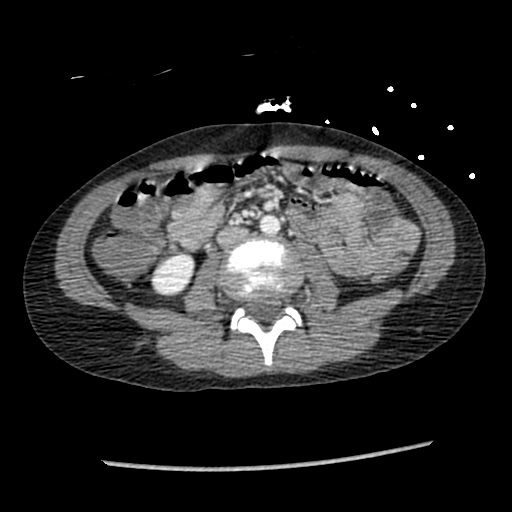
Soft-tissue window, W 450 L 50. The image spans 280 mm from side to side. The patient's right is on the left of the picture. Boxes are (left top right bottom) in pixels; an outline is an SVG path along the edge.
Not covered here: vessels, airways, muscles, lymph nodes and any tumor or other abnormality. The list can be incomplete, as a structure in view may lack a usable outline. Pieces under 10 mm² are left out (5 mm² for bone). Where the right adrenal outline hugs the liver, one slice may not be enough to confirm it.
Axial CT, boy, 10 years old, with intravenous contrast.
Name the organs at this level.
Small intestine, large intestine and right kidney.
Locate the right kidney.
At (152 254 193 295).
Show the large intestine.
Outline M132 184L137 185L155 205L165 242L160 254L141 275L132 280L120 281L110 277L99 267L91 246L100 234L113 229L110 218L113 203Z; (369 255 409 283).
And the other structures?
Small intestine: outline M255 152L306 162L352 164L379 177L392 189L401 210L420 228L421 239L415 252L411 256L384 254L372 264L365 276L347 277L336 273L319 248L308 237L295 232L286 218L288 201L297 190L267 172L237 185L220 201L224 207L223 219L201 246L193 250L176 246L167 234L156 202L142 188V180L158 173L176 172Z
Skeleton: (230 240 284 273); outline M288 307L294 309L298 313L300 316V322L298 324L297 323L292 330L285 329L278 335L273 346L271 363L267 365L264 362L265 361L262 349L255 337L249 332H241L237 328L232 329L231 321L233 315L238 309H242L244 311V314L242 316L243 317L252 320L263 332L267 333L279 319L287 315L285 310Z
Outer skin contour: outline M262 118H285L327 126L373 140L423 167L462 200L479 229L486 263L480 300L464 325L442 345L403 367L358 379L297 387L166 391L98 377L55 355L32 327L23 293L26 257L36 233L49 215L93 176L154 142L193 128Z